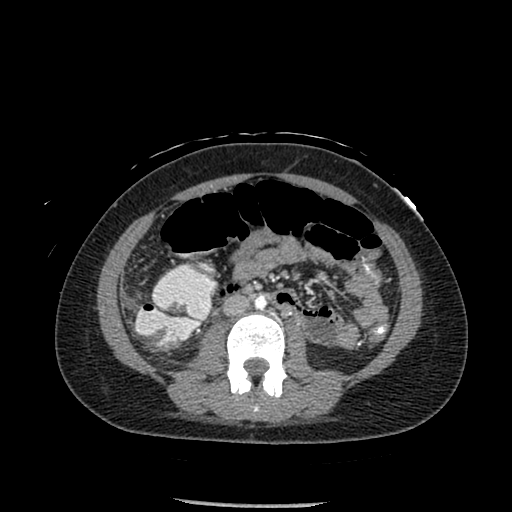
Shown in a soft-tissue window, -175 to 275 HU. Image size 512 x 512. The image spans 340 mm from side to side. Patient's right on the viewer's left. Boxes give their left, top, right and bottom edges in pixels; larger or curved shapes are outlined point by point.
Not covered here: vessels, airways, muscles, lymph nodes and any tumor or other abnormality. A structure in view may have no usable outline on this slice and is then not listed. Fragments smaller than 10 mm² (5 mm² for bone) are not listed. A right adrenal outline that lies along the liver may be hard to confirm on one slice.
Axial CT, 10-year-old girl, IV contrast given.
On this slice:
- Large bowel: outline (193, 261) (210, 264) (217, 272) (217, 285) (209, 313) (199, 328) (173, 349) (151, 349) (141, 341) (134, 329) (138, 310) (152, 299) (154, 285) (166, 272); outline (258, 178) (274, 178) (311, 188) (363, 212) (373, 222) (383, 243) (383, 253) (377, 259) (382, 282) (372, 281) (363, 272) (360, 266) (363, 250) (353, 237) (317, 222) (311, 223) (299, 237) (280, 236) (259, 228) (241, 241) (196, 257) (179, 257) (166, 250) (158, 232) (165, 218) (180, 203); left=368, top=321, right=390, bottom=347
- Duodenum: outline (235, 281) (243, 283) (246, 288) (246, 291) (241, 293) (233, 293) (220, 300) (217, 299) (216, 295) (219, 289) (224, 285)
- Small bowel: outline (314, 224) (347, 236) (358, 245) (357, 267) (378, 289) (387, 310) (388, 319) (364, 327) (353, 349) (310, 341) (298, 320) (290, 312) (274, 308) (271, 302) (274, 290) (288, 287) (305, 307) (331, 305) (349, 324) (353, 321) (354, 309) (361, 301) (347, 291) (344, 285) (347, 276) (342, 269) (308, 259) (273, 267) (260, 279) (243, 281) (231, 277) (232, 253) (251, 235) (265, 230) (275, 236) (296, 239)
- Bone: outline (254, 314) (272, 319) (282, 329) (284, 340) (282, 367) (285, 377) (282, 380) (281, 393) (278, 397) (270, 395) (264, 389) (264, 374) (269, 369) (269, 364) (262, 357) (250, 357) (243, 363) (247, 373) (246, 378) (250, 383) (247, 391) (234, 393) (230, 387) (227, 374) (229, 369) (228, 336) (237, 321)
- Body surface (skin): outline (238, 140) (303, 142) (334, 150) (366, 166) (406, 196) (417, 209) (453, 271) (467, 319) (467, 354) (463, 372) (448, 401) (429, 419) (400, 433) (335, 443) (268, 444) (175, 439) (119, 429) (86, 408) (69, 389) (56, 358) (56, 311) (66, 275) (90, 231) (126, 189) (153, 169) (202, 146)